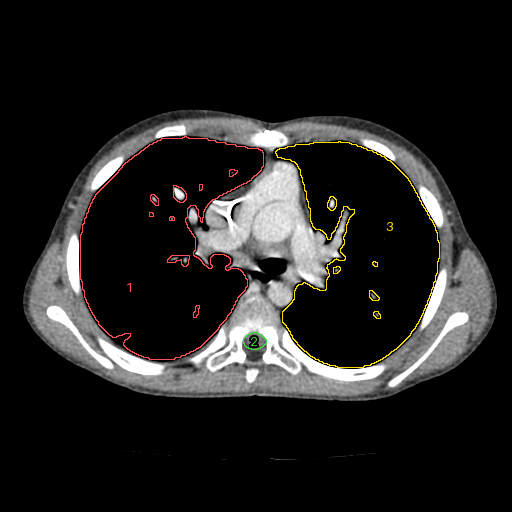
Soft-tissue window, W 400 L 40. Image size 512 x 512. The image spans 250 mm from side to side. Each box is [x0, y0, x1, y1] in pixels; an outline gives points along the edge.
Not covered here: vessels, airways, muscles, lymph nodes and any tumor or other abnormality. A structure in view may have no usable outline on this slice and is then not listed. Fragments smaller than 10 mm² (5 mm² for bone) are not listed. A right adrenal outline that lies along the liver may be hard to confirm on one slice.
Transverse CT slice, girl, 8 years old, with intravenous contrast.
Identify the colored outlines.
1: right lung
2: spinal canal
3: left lung
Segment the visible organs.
The spinal canal is at [243, 332, 266, 349]. Right lung at outline 184,136 258,148 263,152 263,166 251,180 213,199 203,212 202,222 194,205 187,209 185,219 195,237 193,254 209,268 213,254 228,256 230,263 225,268 240,269 247,279 247,286 226,319 200,347 174,359 149,359 123,345 129,333 112,337 92,314 80,279 80,234 95,194 125,162 161,138 with a hole 174,185 186,194 182,202 173,196 with a hole 172,255 188,255 188,263 184,266 180,259 168,262. Left lung: outline 338,141 356,144 390,160 413,186 435,226 439,242 435,281 415,328 396,349 363,367 337,367 315,359 297,344 282,322 282,311 294,298 298,284 305,282 320,290 326,288 327,264 336,258 345,258 340,248 344,243 346,224 354,210 343,207 337,226 327,239 310,221 300,170 293,161 277,157 275,151 295,144. The esophagus is at [247, 268, 284, 286]. Bones: outline 50,306 58,306 61,308 89,347 96,353 106,358 111,363 112,367 108,368 101,364 84,347 75,334 67,326 49,317 47,314 47,309; [66, 236, 78, 290]; [91, 157, 121, 188]; outline 100,341 104,341 136,358 157,365 159,367 159,373 144,375 123,368 104,351; [156, 125, 185, 137]; outline 221,329 223,329 225,335 225,342 223,345 204,356 197,363 194,360 194,358 204,351 214,341; outline 248,323 258,323 261,327 273,327 278,337 279,347 290,356 292,354 284,347 282,341 285,331 304,354 326,366 342,369 380,366 382,369 376,376 369,379 344,381 311,371 300,361 299,370 292,373 276,363 268,363 263,359 267,349 266,339 257,327 254,329 251,327 241,342 241,348 245,354 244,359 241,362 232,361 212,371 207,366 209,357 229,345 229,334 232,329 236,326 244,327; [246, 370, 257, 381]; [252, 129, 287, 146]; [363, 140, 394, 159]; outline 456,312 466,313 468,316 467,320 462,324 450,329 441,338 430,353 412,371 395,385 391,386 389,383 394,378 412,366 430,348 441,333 449,317; outline 421,188 426,189 435,198 439,205 442,213 441,224 438,225 436,223 424,204 420,195; outline 443,271 445,272 446,277 442,297 432,318 423,327 422,324 426,309 430,301 438,276. The skin surface is at outline 182,109 223,111 269,121 322,115 348,116 384,126 414,144 430,159 447,184 493,280 495,314 479,345 462,362 441,375 386,397 361,401 151,395 112,383 55,352 31,327 24,310 24,290 72,184 94,154 116,134 146,118.